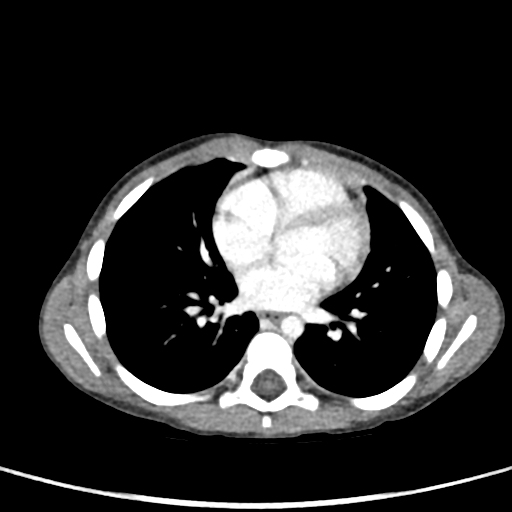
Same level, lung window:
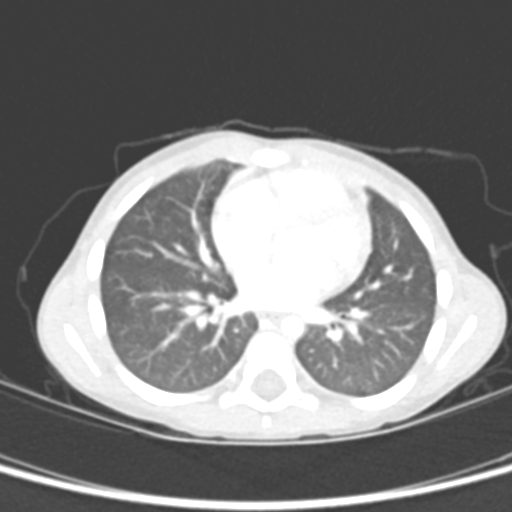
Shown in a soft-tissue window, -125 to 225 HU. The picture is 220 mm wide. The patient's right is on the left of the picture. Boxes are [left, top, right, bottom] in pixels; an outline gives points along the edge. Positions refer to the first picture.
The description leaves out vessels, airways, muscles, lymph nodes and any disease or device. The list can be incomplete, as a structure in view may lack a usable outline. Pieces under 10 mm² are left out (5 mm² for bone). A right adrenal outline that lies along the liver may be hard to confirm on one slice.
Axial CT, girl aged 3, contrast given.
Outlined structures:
Right lung: outline 218,160 237,165 215,198 209,218 213,245 225,272 233,281 235,294 230,299 222,299 215,293 203,296 195,289 174,293 151,292 150,295 157,298 174,296 182,304 177,309 183,318 157,347 163,350 191,322 200,331 211,324 217,327 211,341 202,350 218,345 231,318 239,318 245,326 244,317 252,314 257,328 239,358 220,379 192,391 169,391 133,373 112,346 100,290 104,255 122,217 149,190 179,172 195,170 with a hole 192,207 196,210 210,254 220,264 216,273 210,272 197,255 197,241 189,217 with a hole 154,243 198,267 191,268 167,258
Heart: outline 302,166 329,172 360,199 368,218 367,255 347,285 308,307 297,311 254,309 240,292 214,238 212,219 216,203 224,193 252,178 274,170
Thymus: outline 250,166 256,167 252,174 238,181 228,189 224,190 231,178 236,173
Spinal canal: [252, 368, 284, 399]
Esophagus: [259, 311, 286, 325]
Left lung: outline 369,190 383,197 405,217 427,251 435,274 435,309 423,346 405,374 377,393 350,395 320,384 300,362 296,343 311,326 323,329 323,335 337,346 345,335 359,344 363,342 358,329 370,313 357,306 348,311 336,311 325,307 324,303 358,278 372,251
Skeleton: outline 68,326 71,327 79,337 91,361 96,368 95,370 91,368 67,339 65,334 65,328; [88, 243, 103, 277]; [88, 297, 105, 334]; [116, 183, 147, 215]; outline 121,369 127,371 145,384 158,390 171,394 183,394 189,396 191,399 185,403 175,405 160,405 153,403 139,395 125,383 119,373; outline 263,333 275,334 286,342 291,353 291,363 297,386 304,394 315,400 316,405 313,408 289,405 274,411 263,411 244,403 222,404 223,396 235,391 240,386 248,360 250,344 with a hole 266,368 275,370 286,384 285,391 268,402 259,398 250,387 254,377; [253, 150, 285, 166]; outline 409,377 413,380 411,387 404,395 394,403 380,409 364,409 357,405 357,400 380,394; [403, 205, 432, 246]; [425, 321, 445, 358]; [438, 272, 451, 303]; outline 469,318 473,318 475,321 473,330 449,356 448,359 443,364 441,364 441,358 447,352 463,325
Outer skin contour: outline 218,132 278,141 317,140 336,144 372,158 414,186 431,205 458,250 491,283 503,303 505,325 491,354 470,375 412,415 353,433 287,439 234,439 180,431 115,409 73,385 50,360 40,337 40,312 50,285 102,199 127,172 175,144